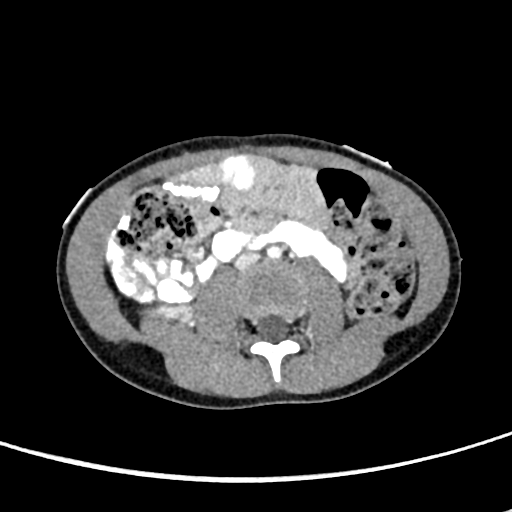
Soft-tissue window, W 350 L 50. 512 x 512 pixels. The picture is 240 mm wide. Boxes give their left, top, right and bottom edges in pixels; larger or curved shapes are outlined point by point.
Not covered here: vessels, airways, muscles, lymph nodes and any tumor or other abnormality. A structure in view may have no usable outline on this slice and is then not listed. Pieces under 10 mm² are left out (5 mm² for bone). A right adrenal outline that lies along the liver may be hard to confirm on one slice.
Axial CT, female aged 3, contrast given.
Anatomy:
| Label | Position |
|---|---|
| Small intestine | outline (237, 154) (258, 154) (283, 164) (315, 168) (313, 182) (323, 207) (325, 238) (354, 259) (355, 275) (341, 283) (316, 259) (299, 258) (286, 243) (277, 241) (263, 249) (240, 252) (230, 263) (216, 267) (195, 298) (193, 327) (142, 315) (140, 304) (124, 295) (112, 277) (106, 259) (112, 229) (126, 212) (127, 227) (119, 227) (113, 233) (120, 247) (135, 260) (161, 255) (203, 259) (206, 256) (205, 241) (221, 228) (231, 228) (232, 221) (222, 217) (217, 201) (176, 195) (164, 189) (161, 183) (170, 176); 39.5 cm² |
| Large intestine | outline (150, 185) (174, 197) (217, 204) (220, 226) (188, 252) (164, 251) (142, 258) (133, 257) (119, 243) (115, 232) (129, 226) (130, 213) (127, 207) (132, 194) (137, 189); outline (326, 166) (347, 168) (361, 175) (391, 206) (411, 240) (415, 258) (412, 290) (404, 301) (384, 315) (370, 318) (351, 318) (348, 315) (345, 292) (357, 274) (356, 260) (326, 235) (326, 213) (315, 180) (317, 169); 32.3 cm² |
| Bones | outline (285, 340) (295, 342) (299, 346) (299, 349) (296, 352) (287, 353) (281, 358) (279, 366) (280, 379) (279, 381) (276, 381) (274, 379) (272, 368) (267, 358) (261, 354) (253, 353) (250, 350) (250, 348) (255, 343) (261, 341) (276, 345) |
| Skin surface | outline (267, 133) (309, 136) (354, 148) (389, 164) (432, 197) (451, 226) (461, 265) (459, 293) (446, 327) (426, 351) (393, 375) (360, 393) (334, 401) (246, 409) (204, 409) (175, 403) (130, 385) (91, 354) (75, 332) (62, 305) (56, 263) (62, 229) (69, 213) (96, 183) (151, 150) (200, 136) |